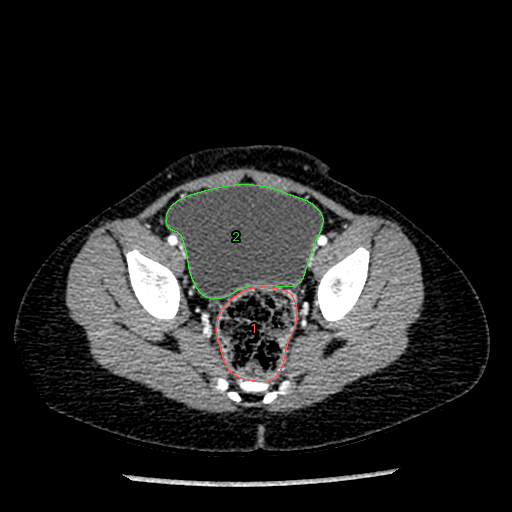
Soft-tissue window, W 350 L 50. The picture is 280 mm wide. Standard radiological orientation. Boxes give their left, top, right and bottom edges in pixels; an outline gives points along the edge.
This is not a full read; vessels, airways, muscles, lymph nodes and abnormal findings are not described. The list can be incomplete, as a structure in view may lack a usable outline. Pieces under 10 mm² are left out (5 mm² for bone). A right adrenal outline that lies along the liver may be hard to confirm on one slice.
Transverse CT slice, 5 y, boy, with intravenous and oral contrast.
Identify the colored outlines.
1: rectum
2: bladder
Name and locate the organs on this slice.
Bladder at outline (235, 184) (274, 188) (307, 200) (320, 211) (323, 218) (321, 230) (303, 278) (296, 285) (250, 285) (221, 298) (206, 297) (196, 288) (182, 238) (166, 225) (166, 213) (173, 203) (185, 196); area 39.7 cm². Rectum: outline (262, 286) (289, 292) (295, 301) (297, 315) (279, 373) (271, 380) (255, 381) (230, 372) (222, 357) (216, 327) (218, 315) (229, 300) (244, 290); area 18.2 cm². Bone: outline (133, 250) (137, 250) (142, 255) (165, 267) (175, 278) (180, 298) (177, 311) (172, 318) (157, 318) (139, 301) (131, 284) (126, 257) (126, 254); left=217, top=378, right=227, bottom=391; left=228, top=392, right=240, bottom=401; left=240, top=381, right=267, bottom=390; outline (284, 382) (287, 383) (287, 386) (283, 389) (285, 393) (277, 393) (276, 396) (270, 402) (265, 403) (265, 396) (271, 392) (279, 392); outline (360, 247) (369, 253) (363, 287) (351, 309) (338, 320) (327, 320) (322, 313) (317, 296) (320, 282) (332, 267). Body surface (skin) at outline (254, 144) (290, 146) (319, 158) (347, 185) (398, 210) (451, 257) (473, 286) (487, 320) (489, 353) (478, 380) (457, 399) (393, 429) (358, 441) (301, 453) (263, 450) (223, 453) (164, 447) (97, 429) (56, 411) (34, 383) (14, 334) (20, 301) (38, 268) (72, 232) (174, 160) (206, 148).